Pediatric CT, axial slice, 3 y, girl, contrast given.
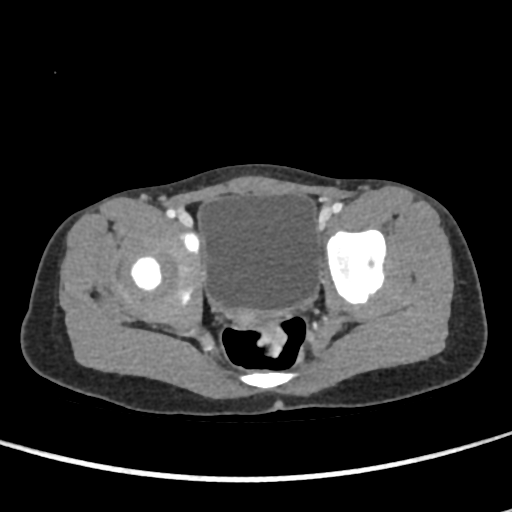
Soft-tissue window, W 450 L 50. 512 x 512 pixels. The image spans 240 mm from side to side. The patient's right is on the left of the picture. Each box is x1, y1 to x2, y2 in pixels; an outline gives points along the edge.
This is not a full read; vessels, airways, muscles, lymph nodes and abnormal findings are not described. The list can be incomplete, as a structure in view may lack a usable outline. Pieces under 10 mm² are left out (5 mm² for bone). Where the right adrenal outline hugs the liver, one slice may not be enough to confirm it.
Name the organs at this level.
Right femoral head, urinary bladder, rectum and uterus and cervix.
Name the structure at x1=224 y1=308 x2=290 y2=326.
Uterus and cervix.
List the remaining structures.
- Right femoral head: x1=129 y1=255 x2=162 y2=291; 2.1 cm²
- Urinary bladder: outline [285, 192, 303, 194, 315, 205, 320, 244, 320, 279, 316, 289, 304, 301, 288, 308, 221, 307, 214, 304, 208, 298, 204, 281, 198, 221, 200, 205, 206, 200, 224, 196, 267, 196]; 28.2 cm²
- Rectum: outline [295, 314, 303, 316, 308, 327, 302, 360, 296, 367, 286, 371, 245, 372, 236, 368, 225, 356, 219, 337, 223, 325, 248, 328]; 8.7 cm²
- Other bones: x1=183 y1=234 x2=198 y2=252; x1=241 y1=373 x2=293 y2=388; outline [371, 229, 377, 230, 384, 239, 385, 255, 382, 263, 384, 277, 381, 286, 370, 294, 365, 302, 355, 304, 346, 300, 336, 289, 328, 263, 327, 244, 330, 238, 339, 231, 356, 233]
- Skin surface: outline [241, 164, 288, 166, 336, 178, 388, 180, 414, 188, 441, 204, 465, 239, 483, 299, 487, 337, 481, 359, 473, 370, 447, 386, 378, 405, 302, 409, 262, 415, 158, 417, 135, 413, 71, 391, 46, 379, 31, 367, 22, 350, 22, 323, 44, 250, 67, 218, 119, 192]